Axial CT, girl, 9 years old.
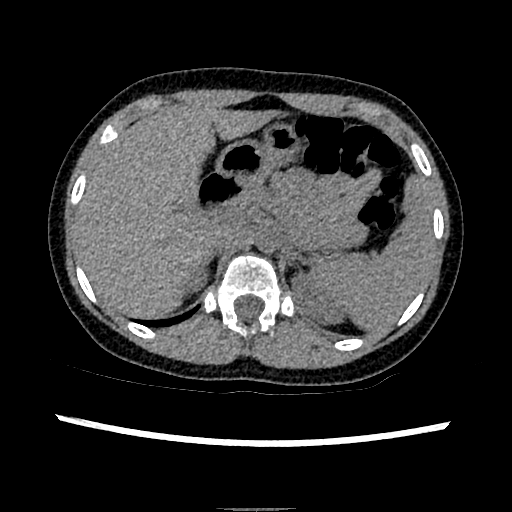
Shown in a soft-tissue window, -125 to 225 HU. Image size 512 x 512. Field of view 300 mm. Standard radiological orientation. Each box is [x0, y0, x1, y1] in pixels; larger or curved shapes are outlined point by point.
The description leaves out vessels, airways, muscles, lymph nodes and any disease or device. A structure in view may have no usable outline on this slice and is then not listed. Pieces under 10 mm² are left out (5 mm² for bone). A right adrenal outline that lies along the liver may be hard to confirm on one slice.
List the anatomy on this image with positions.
The spinal canal is at [234, 294, 264, 319]. Right lung at [147, 316, 184, 325]. The liver is at outline 178,106 279,110 281,113 254,131 234,139 225,140 217,133 214,135 215,142 199,169 193,206 201,216 235,221 239,229 231,238 216,243 190,271 173,310 156,316 133,315 108,303 88,278 78,249 78,214 90,174 105,150 140,120. Spleen: outline 412,174 422,180 429,199 431,244 425,270 415,293 394,319 381,326 364,329 352,320 314,276 312,268 316,265 338,265 380,253 402,229 404,185. Stomach: outline 273,124 285,124 295,134 300,145 299,155 295,160 278,167 264,182 255,187 249,187 237,177 222,173 216,168 216,159 222,150 247,138 261,142 265,129. Pancreas at outline 259,187 270,188 274,193 278,202 278,210 276,213 271,213 261,205 254,203 245,210 245,214 242,218 235,219 220,214 220,211 230,202 239,198 246,192; [308, 252, 365, 264]. The duodenum is at [195, 172, 245, 215]. Small intestine: outline 295,165 324,177 342,175 352,179 361,177 370,167 381,171 375,187 355,211 355,219 369,229 361,245 318,251 304,251 295,246 282,223 280,202 270,183 277,171. Large intestine: outline 307,114 334,116 351,124 368,124 385,132 398,147 399,164 394,169 386,169 369,163 364,173 357,177 342,173 325,175 316,171 302,160 304,142 294,129 294,120; [357, 175, 401, 231]. Right adrenal gland: [201, 244, 223, 266]. Left adrenal gland at [285, 255, 300, 272]. Right kidney: [185, 268, 209, 294]. Left kidney at [290, 272, 345, 324]. Skeleton at [71, 176, 85, 203]; [77, 268, 95, 301]; [101, 126, 117, 142]; [128, 322, 154, 338]; [204, 292, 215, 311]; outline 240,256 253,256 266,261 275,274 279,290 279,307 273,316 273,324 265,330 262,329 259,320 265,302 254,293 240,294 233,301 233,310 237,320 235,324 241,332 230,328 223,322 218,303 218,291 228,266; [282, 296, 293, 315]; [335, 339, 361, 350]; [399, 294, 422, 323]; outline 413,145 419,147 426,157 430,166 430,173 428,175 425,174 418,165 412,151; [433, 209, 443, 237]. Outer skin contour at outline 213,67 324,74 375,86 398,98 417,116 443,155 457,187 463,219 457,277 445,307 428,334 387,371 355,383 329,387 183,379 135,365 108,352 87,333 66,304 50,258 48,212 56,176 71,145 94,115 131,84 166,72.